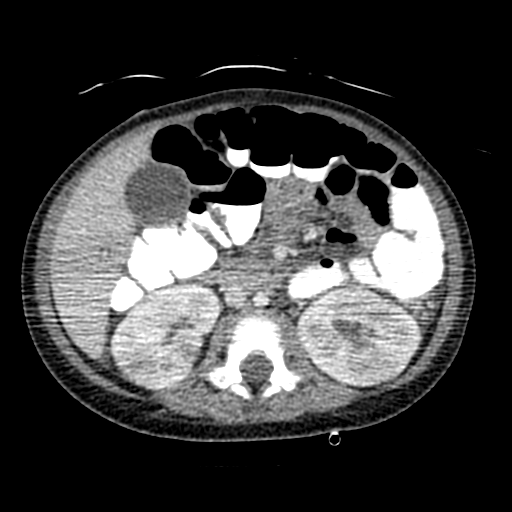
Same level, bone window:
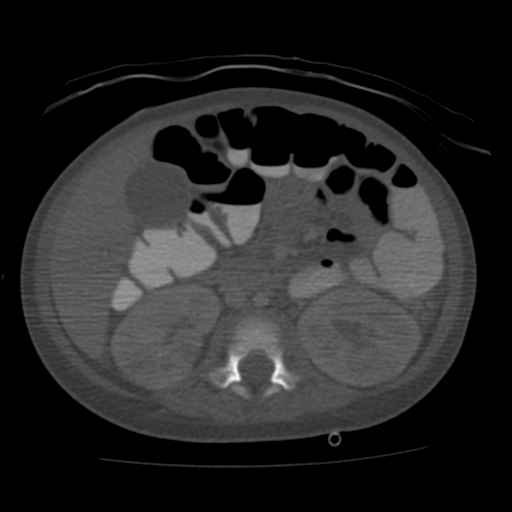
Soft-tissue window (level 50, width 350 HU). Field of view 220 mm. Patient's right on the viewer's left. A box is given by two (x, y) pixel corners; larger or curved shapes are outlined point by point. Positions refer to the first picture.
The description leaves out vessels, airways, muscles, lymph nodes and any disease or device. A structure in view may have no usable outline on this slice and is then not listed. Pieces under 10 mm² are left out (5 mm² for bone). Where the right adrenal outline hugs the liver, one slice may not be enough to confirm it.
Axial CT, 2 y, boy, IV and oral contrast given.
Anatomy:
Liver: outline (151, 128) (155, 128) (155, 132) (147, 161) (129, 174) (122, 190) (125, 209) (136, 226) (129, 252) (111, 291) (104, 335) (105, 359) (98, 362) (77, 346) (58, 313) (50, 280) (52, 245) (70, 198) (82, 179) (115, 149); 22.3 cm²
Right kidney: outline (184, 284) (203, 286) (215, 292) (220, 304) (217, 318) (211, 330) (201, 336) (200, 351) (184, 380) (162, 389) (138, 386) (118, 370) (111, 350) (112, 336) (122, 320) (147, 294); 15.1 cm²
Large intestine: outline (256, 104) (281, 104) (331, 116) (376, 138) (404, 159) (421, 180) (440, 227) (444, 272) (438, 285) (405, 301) (354, 284) (338, 285) (306, 301) (298, 300) (289, 293) (287, 283) (294, 271) (325, 255) (366, 257) (394, 223) (387, 179) (380, 173) (356, 170) (340, 160) (317, 182) (292, 175) (267, 177) (259, 227) (250, 241) (224, 250) (210, 267) (195, 275) (152, 289) (131, 305) (114, 309) (113, 291) (137, 231) (147, 226) (173, 226) (184, 217) (188, 207) (189, 185) (185, 176) (169, 165) (149, 162) (157, 131) (168, 124) (191, 122) (198, 114); 62.3 cm²
Gallbladder: outline (145, 165) (170, 168) (179, 173) (185, 180) (187, 187) (186, 205) (182, 216) (176, 222) (169, 225) (151, 225) (135, 219) (128, 211) (124, 198) (125, 186) (132, 174); 5.9 cm²
Duodenum: (196, 271)-(281, 288); 2.3 cm²
Small intestine: outline (340, 162) (359, 174) (381, 176) (388, 187) (392, 224) (375, 237) (368, 253) (320, 253) (317, 244) (270, 245) (258, 240) (272, 180) (290, 177) (317, 185); 16.6 cm²
Left kidney: outline (348, 287) (371, 290) (395, 303) (419, 327) (420, 338) (414, 353) (404, 368) (389, 380) (365, 386) (339, 381) (314, 364) (300, 339) (298, 321) (304, 311) (328, 292); 16.8 cm²
Bones: outline (254, 317) (267, 320) (277, 328) (274, 331) (278, 334) (279, 341) (277, 344) (282, 349) (283, 363) (289, 372) (299, 377) (290, 390) (281, 386) (278, 391) (268, 396) (264, 395) (265, 391) (272, 385) (269, 379) (274, 366) (261, 349) (250, 351) (238, 366) (241, 374) (241, 380) (238, 384) (245, 389) (248, 397) (235, 392) (230, 385) (222, 388) (210, 378) (211, 372) (226, 364) (229, 346) (235, 341) (232, 337) (235, 335) (236, 327) (244, 319)
Skin surface: outline (233, 89) (308, 94) (347, 104) (375, 117) (403, 137) (440, 174) (461, 207) (475, 260) (474, 297) (461, 344) (436, 384) (411, 406) (384, 421) (337, 434) (265, 441) (196, 442) (147, 435) (118, 425) (76, 400) (50, 373) (32, 341) (22, 306) (22, 255) (34, 215) (53, 183) (86, 148) (130, 116) (185, 98)